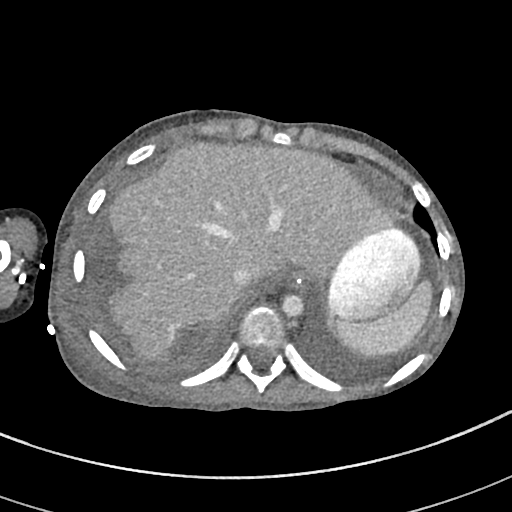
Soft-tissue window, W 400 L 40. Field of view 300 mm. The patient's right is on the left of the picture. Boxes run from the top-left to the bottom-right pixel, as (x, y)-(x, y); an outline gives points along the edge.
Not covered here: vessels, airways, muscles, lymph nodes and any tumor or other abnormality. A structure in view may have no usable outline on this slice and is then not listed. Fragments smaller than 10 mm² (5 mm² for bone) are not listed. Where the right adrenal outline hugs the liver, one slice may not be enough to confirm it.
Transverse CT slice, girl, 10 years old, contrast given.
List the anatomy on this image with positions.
The vertebral canal is at (249, 347)-(272, 369). The left lung is at outline (417, 207) (421, 207) (427, 213) (432, 224) (433, 236) (415, 219) (414, 214). Esophagus at (288, 270)-(311, 291). Liver at outline (199, 142) (298, 149) (329, 158) (349, 172) (391, 214) (395, 224) (355, 238) (324, 279) (318, 279) (297, 265) (258, 277) (221, 322) (183, 329) (176, 336) (171, 356) (160, 362) (149, 362) (129, 348) (108, 309) (108, 296) (123, 289) (127, 283) (110, 224) (110, 209) (120, 191) (155, 171) (171, 152). Spleen: outline (423, 280) (431, 283) (431, 306) (418, 334) (401, 351) (381, 358) (367, 357) (348, 349) (335, 337) (328, 322) (330, 318) (356, 323) (381, 318) (399, 307). Stomach: outline (396, 227) (414, 240) (419, 251) (420, 272) (413, 289) (393, 309) (372, 319) (354, 321) (330, 316) (329, 281) (343, 253) (366, 234). Bone at (73, 251)-(84, 281); (88, 190)-(105, 213); outline (90, 331) (95, 332) (106, 343) (116, 355) (123, 368) (111, 362) (99, 351) (91, 340); (128, 146)-(153, 163); outline (234, 342) (237, 345) (237, 354) (223, 373) (201, 384) (192, 386) (186, 386) (182, 384) (184, 380) (205, 371) (219, 361); outline (244, 355) (251, 366) (251, 372) (260, 377) (268, 376) (272, 373) (271, 367) (278, 356) (281, 357) (281, 360) (285, 367) (264, 387) (261, 392) (258, 390) (256, 384) (240, 369) (238, 365) (238, 362); (249, 307)-(272, 317); (250, 335)-(265, 347); (274, 134)-(289, 143); outline (289, 344) (313, 370) (337, 384) (340, 388) (338, 390) (327, 390) (314, 385) (304, 379) (292, 364) (290, 356) (286, 353) (286, 347); outline (421, 354) (424, 356) (424, 358) (421, 363) (411, 373) (394, 383) (386, 385) (398, 370); (413, 184)-(429, 206); (438, 233)-(450, 259); (439, 288)-(451, 315). Body surface (skin): outline (196, 109) (232, 110) (280, 122) (321, 122) (353, 128) (390, 146) (421, 175) (455, 232) (465, 279) (457, 321) (443, 349) (426, 371) (385, 395) (306, 411) (148, 407) (97, 393) (74, 376) (50, 331) (43, 285) (23, 313) (1, 322) (1, 209) (27, 210) (48, 227) (53, 227) (84, 177) (115, 145) (148, 122).